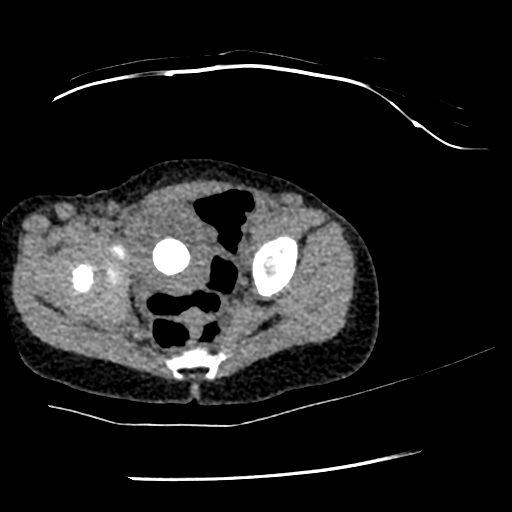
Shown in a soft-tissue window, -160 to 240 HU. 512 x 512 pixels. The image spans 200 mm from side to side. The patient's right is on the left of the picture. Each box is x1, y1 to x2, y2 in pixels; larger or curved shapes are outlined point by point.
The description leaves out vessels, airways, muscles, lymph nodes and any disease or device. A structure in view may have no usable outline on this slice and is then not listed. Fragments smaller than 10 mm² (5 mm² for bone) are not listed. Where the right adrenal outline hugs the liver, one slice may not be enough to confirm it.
Axial CT image, male, younger than 2 years.
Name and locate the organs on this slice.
- Right femoral head: x1=72 y1=264 x2=93 y2=291
- Urinary bladder: outline [155, 206, 182, 208, 203, 227, 208, 240, 208, 259, 205, 272, 197, 283, 173, 289, 156, 287, 144, 281, 133, 268, 124, 240, 126, 226, 138, 212]
- Large intestine: outline [229, 187, 252, 190, 259, 204, 247, 229, 240, 282, 223, 312, 208, 317, 142, 316, 135, 300, 138, 282, 156, 290, 175, 291, 191, 288, 205, 279, 210, 262, 210, 237, 186, 204]
- Rectum: x1=149 y1=317 x2=224 y2=351
- Other bones: x1=113 y1=247 x2=123 y2=257; outline [197, 349, 203, 350, 209, 356, 216, 357, 221, 353, 225, 356, 225, 358, 222, 359, 218, 364, 214, 376, 211, 378, 207, 377, 206, 375, 210, 370, 207, 366, 196, 365, 191, 367, 184, 366, 177, 368, 176, 372, 181, 377, 176, 377, 166, 362, 168, 360, 180, 357, 186, 352]; x1=252 y1=237 x2=297 y2=296
- Skin surface: outline [186, 158, 227, 162, 296, 184, 330, 206, 355, 229, 375, 270, 379, 319, 367, 358, 351, 374, 331, 383, 243, 405, 158, 405, 79, 391, 41, 375, 26, 362, 1, 307, 5, 303, 0, 271, 1, 215, 32, 196, 92, 192, 112, 186, 155, 164]